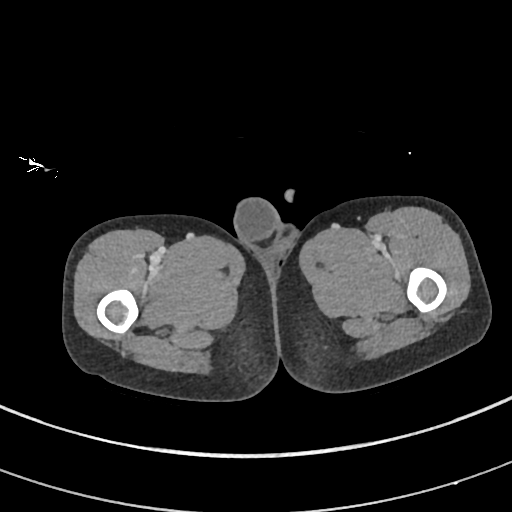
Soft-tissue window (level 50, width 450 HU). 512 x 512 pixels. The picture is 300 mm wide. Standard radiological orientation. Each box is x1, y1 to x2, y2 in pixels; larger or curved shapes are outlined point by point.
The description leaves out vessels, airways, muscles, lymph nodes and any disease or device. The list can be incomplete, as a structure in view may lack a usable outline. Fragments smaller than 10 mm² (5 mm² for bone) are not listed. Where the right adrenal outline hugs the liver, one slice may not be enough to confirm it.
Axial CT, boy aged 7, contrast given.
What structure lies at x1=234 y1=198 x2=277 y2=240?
Gonad (testis).
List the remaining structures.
- Bones: x1=97 y1=289 x2=138 y2=333; x1=407 y1=267 x2=446 y2=312
- Skin surface: outline [371, 196, 431, 198, 447, 206, 461, 220, 475, 248, 491, 305, 489, 325, 477, 343, 428, 369, 372, 389, 351, 393, 318, 391, 280, 373, 254, 395, 235, 401, 182, 401, 131, 391, 83, 371, 69, 355, 62, 333, 64, 269, 73, 245, 92, 227, 114, 218, 143, 214, 180, 214, 226, 225, 238, 205, 248, 198, 269, 202, 288, 222, 301, 225, 341, 203]